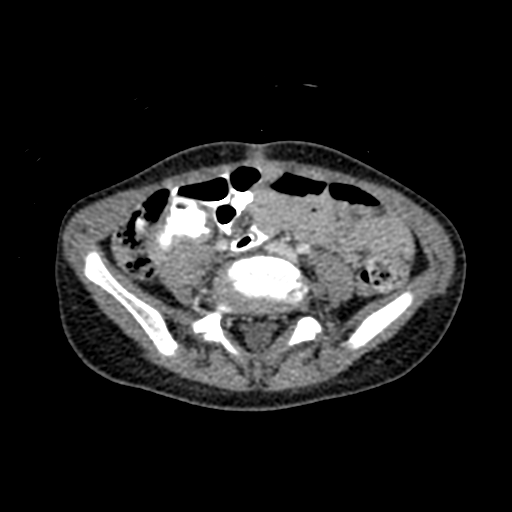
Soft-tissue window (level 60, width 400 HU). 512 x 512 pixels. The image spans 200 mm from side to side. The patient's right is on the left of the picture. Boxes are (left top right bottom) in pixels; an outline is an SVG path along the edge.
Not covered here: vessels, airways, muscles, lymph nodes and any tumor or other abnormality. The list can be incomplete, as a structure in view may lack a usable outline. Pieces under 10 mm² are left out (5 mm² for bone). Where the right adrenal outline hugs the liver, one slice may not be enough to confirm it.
CT, axial slice, boy, younger than 2 years, IV and oral contrast given.
Structures:
| Label | Position |
|---|---|
| Large bowel | outline M163 186H168L171 193L169 207L159 231L161 257L154 274L146 280H139L125 273L117 265L112 254L111 235L147 194Z; outline M393 252L401 255L411 265V274L408 281L396 289L387 291L375 297L369 298L364 296L359 283V275L362 267L370 260L380 258Z; area 8.1 cm² |
| Small bowel | outline M247 163L328 180L348 181L374 193L399 215L413 235V263L399 251H389L367 259L356 270L330 251L314 243L299 242L285 232L256 247L235 252L230 236L218 227L211 230L206 242L165 254L160 235L171 206L172 186Z; area 25.6 cm² |
| Bone | outline M91 252H95L99 256L111 276L126 291L158 312L168 333L177 345L171 355H165L157 348L140 323L118 299L86 276V257Z; outline M215 312H219V324L222 333L236 351V353H233L228 350L220 341L205 339L204 332L194 331L193 324L195 322L208 314Z; outline M265 256L286 260L297 271L295 280L298 285L287 293L285 299L245 295L234 288L233 281L228 276V270L235 262L245 258Z; (289 317 320 345); outline M406 292L411 295V301L409 305L396 318L363 345L355 348L352 347L349 343V340L363 321L374 312L381 309Z |
| Body surface (skin) | outline M271 141H305L343 152L410 188L447 217L463 246L465 280L455 315L437 345L410 371L383 385L344 397L269 411H229L193 405L110 381L91 370L70 346L58 310L55 254L60 226L68 211L84 197L187 148L215 142Z |